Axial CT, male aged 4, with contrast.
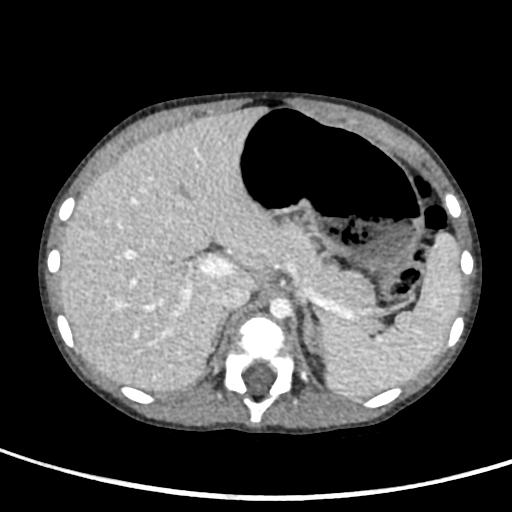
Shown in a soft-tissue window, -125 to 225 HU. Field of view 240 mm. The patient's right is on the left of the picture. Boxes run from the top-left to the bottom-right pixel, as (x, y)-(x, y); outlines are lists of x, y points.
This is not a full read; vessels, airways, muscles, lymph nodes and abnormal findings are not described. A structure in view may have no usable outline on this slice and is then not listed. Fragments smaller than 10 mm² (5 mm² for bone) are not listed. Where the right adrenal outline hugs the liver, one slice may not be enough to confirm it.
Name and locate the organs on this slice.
- Liver: outline (253, 107) (264, 109) (247, 127) (239, 143) (237, 177) (247, 202) (275, 225) (265, 265) (261, 269) (240, 266) (254, 279) (255, 287) (252, 290) (233, 287) (226, 292) (203, 368) (190, 384) (176, 389) (148, 389) (110, 378) (82, 350) (62, 300) (62, 250) (68, 223) (78, 200) (103, 172) (139, 144) (197, 120); area 88.9 cm²
- Right adrenal: outline (224, 313) (226, 313) (227, 315) (225, 322) (215, 348) (210, 353) (216, 330)
- Stomach: outline (278, 106) (292, 106) (320, 120) (358, 132) (395, 157) (408, 172) (421, 202) (421, 222) (413, 247) (386, 281) (382, 281) (375, 271) (330, 248) (316, 234) (303, 209) (265, 213) (256, 209) (248, 199) (238, 171) (240, 146) (251, 124) (265, 111); area 43.0 cm²
- Vertebral canal: (244, 362)-(272, 390)
- Pancreas: outline (286, 224) (299, 227) (308, 236) (326, 268) (355, 272) (370, 282) (375, 297) (373, 312) (384, 325) (383, 328) (371, 334) (359, 325) (323, 320) (318, 316) (315, 308) (345, 318) (350, 318) (353, 312) (311, 293) (300, 284) (293, 263) (278, 260) (270, 255) (270, 246) (275, 235); area 10.6 cm²
- Left adrenal: (302, 308)-(322, 354); area 1.3 cm²
- Spleen: outline (441, 232) (452, 235) (457, 243) (461, 285) (453, 321) (439, 350) (413, 376) (378, 392) (344, 394) (330, 391) (324, 376) (322, 322) (355, 326) (371, 338) (388, 329) (398, 314) (411, 311) (416, 306) (430, 253); area 22.6 cm²
- Small bowel: (322, 256)-(339, 267)
- Large bowel: outline (419, 244) (425, 244) (428, 247) (425, 267) (419, 281) (408, 296) (397, 300) (388, 300) (382, 292) (382, 286) (390, 280) (400, 264); outline (414, 174) (419, 174) (428, 181) (433, 193) (432, 198) (436, 202) (443, 205) (447, 215) (447, 227) (438, 231) (428, 238) (426, 238) (422, 233) (424, 209) (422, 199) (414, 179); area 5.6 cm²
- Bone: (47, 250)-(60, 272); (57, 316)-(73, 346); (59, 198)-(74, 220); (122, 387)-(152, 403); outline (257, 317) (271, 321) (280, 329) (283, 337) (282, 344) (274, 356) (288, 357) (292, 362) (292, 369) (289, 388) (274, 398) (261, 413) (258, 421) (252, 421) (251, 410) (244, 400) (248, 399) (258, 404) (269, 399) (272, 396) (271, 387) (277, 378) (277, 368) (269, 359) (261, 356) (254, 357) (241, 371) (241, 379) (246, 389) (241, 393) (229, 389) (226, 385) (226, 361) (230, 354) (246, 353) (240, 343) (243, 337) (240, 330) (247, 321); (365, 388)-(400, 407); (446, 195)-(460, 217); (448, 318)-(463, 345); (461, 251)-(472, 273)
- Body surface (skin): outline (243, 91) (334, 96) (372, 106) (395, 117) (433, 148) (468, 204) (481, 252) (481, 290) (467, 339) (452, 365) (430, 390) (380, 423) (306, 435) (159, 430) (124, 414) (93, 392) (70, 368) (52, 337) (38, 284) (40, 239) (52, 202) (76, 166) (113, 127) (147, 106) (175, 98)